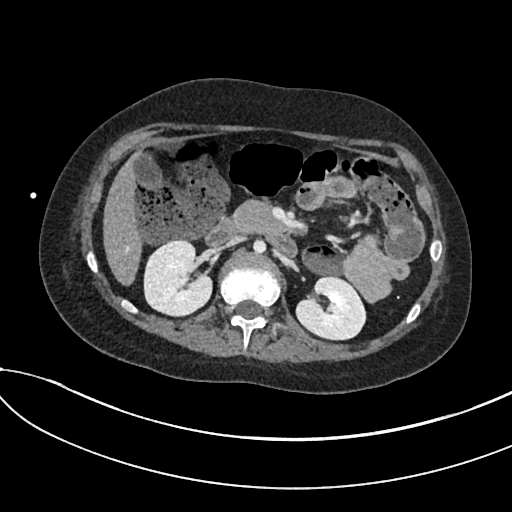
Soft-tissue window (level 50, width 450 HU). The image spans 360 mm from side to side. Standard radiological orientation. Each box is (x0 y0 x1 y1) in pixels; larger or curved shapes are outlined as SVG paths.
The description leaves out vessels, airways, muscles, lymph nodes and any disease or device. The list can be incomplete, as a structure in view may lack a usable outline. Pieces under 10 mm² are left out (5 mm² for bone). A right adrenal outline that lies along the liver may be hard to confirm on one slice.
Pediatric CT, axial slice, boy, 12 years old, with contrast.
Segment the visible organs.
| Structure | Location |
|---|---|
| Spinal canal | (236 300 261 319) |
| Liver | outline M142 148L131 163V173L136 181L132 209L141 244L140 256L133 282L130 285H123L114 277L106 258L103 243V215L114 179L129 157Z |
| Gallbladder | (133 150 161 186) |
| Pancreas | (232 200 284 234) |
| Duodenum | (205 219 238 247); (267 234 297 258) |
| Small intestine | (173 139 220 161); outline M249 142L282 143L300 149L305 155L330 148L343 157L373 158L408 195L423 224L424 246L409 263V275L397 281L385 298L374 304L367 303L345 277V258L367 234H377L379 249L386 253L384 240L390 230L384 223L382 209L361 194L342 198L327 196L317 209L303 210L294 200V193L302 183L300 181L283 188L276 196L254 197L248 194L241 186L229 181L228 165L233 152Z |
| Large intestine | outline M201 154L213 161L229 186L225 211L199 239H171L155 246L146 245L136 222L137 186L155 188L171 176L177 164L195 161Z; outline M169 142L180 143L173 150L171 155H169L164 150L154 148L155 144Z; (301 244 343 276) |
| Right kidney | outline M173 241H186L195 250L193 263L180 277L177 290L179 292L186 290L205 276H208L212 283L211 293L205 304L183 316H172L157 311L148 303L144 294V274L148 258L162 245Z |
| Left kidney | outline M325 276H334L349 283L365 309L363 326L355 336L349 339L331 340L315 335L307 330L296 316V305L302 300H315L324 312L328 308L330 299L323 293L318 294L314 288L316 281Z |
| Skeleton | (87 253 97 271); (122 300 136 312); (221 269 279 305); outline M237 315L241 316L245 320H252L254 318L261 317L265 321L262 327H255L251 330L245 347L243 328L240 325H232L231 323L232 318Z; (406 305 419 322); (430 242 441 261) |
| Outer skin contour | outline M204 78H234L284 88H315L361 96L389 109L416 132L457 195L471 248V293L467 316L458 337L440 358L417 373L379 387L340 395H317L254 383H216L168 377L100 353L66 324L46 291L38 255L46 207L62 170L86 138L118 112L169 86Z |